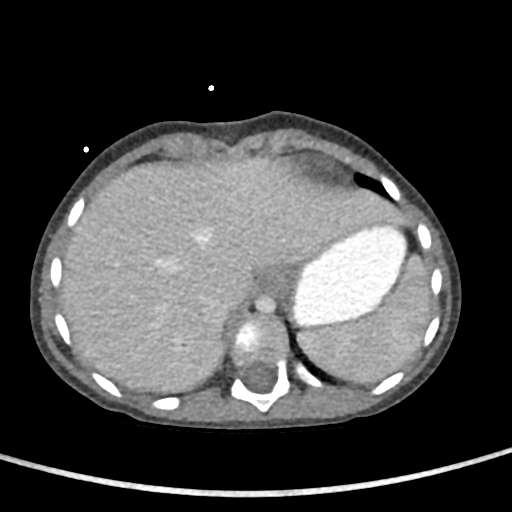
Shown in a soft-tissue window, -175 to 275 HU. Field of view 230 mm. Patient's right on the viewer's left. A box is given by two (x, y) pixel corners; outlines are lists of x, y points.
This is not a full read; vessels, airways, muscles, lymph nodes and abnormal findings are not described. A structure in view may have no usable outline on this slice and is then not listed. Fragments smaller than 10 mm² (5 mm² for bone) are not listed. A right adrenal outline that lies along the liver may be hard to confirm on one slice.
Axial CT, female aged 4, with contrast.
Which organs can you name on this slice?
Spinal canal, left lung, heart, esophagus, liver, spleen and stomach.
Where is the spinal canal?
At (242, 363)-(277, 393).
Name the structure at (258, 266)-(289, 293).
Esophagus.
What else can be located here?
- Left lung: (357, 176)-(377, 189)
- Heart: (293, 153)-(350, 184)
- Liver: outline (262, 155) (287, 157) (307, 177) (322, 184) (370, 190) (411, 222) (375, 220) (362, 223) (337, 234) (302, 257) (261, 267) (247, 292) (229, 313) (223, 352) (217, 367) (205, 381) (194, 387) (171, 392) (138, 392) (97, 371) (83, 356) (66, 321) (62, 281) (74, 232) (98, 193) (119, 174) (147, 164)
- Spleen: outline (414, 253) (420, 257) (427, 271) (432, 303) (417, 349) (403, 368) (381, 381) (359, 382) (326, 370) (306, 354) (297, 340) (298, 332) (346, 326) (374, 314) (398, 287)
- Stomach: outline (382, 222) (397, 224) (407, 241) (400, 277) (383, 303) (356, 321) (317, 327) (296, 325) (287, 309) (296, 266) (342, 234) (366, 224)
- Bones: (50, 259)-(61, 285); (55, 315)-(69, 342); (68, 199)-(83, 225); (94, 374)-(119, 395); (154, 398)-(178, 409); outline (281, 360) (285, 364) (285, 373) (289, 386) (287, 391) (278, 397) (266, 410) (262, 411) (251, 402) (239, 399) (232, 394) (232, 386) (236, 380) (239, 380) (244, 387) (250, 392) (256, 394) (270, 393) (278, 380) (278, 362); (236, 324)-(259, 350); (298, 366)-(319, 386); (374, 373)-(402, 393); (382, 178)-(399, 199); (418, 225)-(430, 247); (424, 318)-(438, 344); (431, 270)-(441, 293)
- Skin surface: outline (269, 112) (301, 114) (354, 134) (383, 156) (431, 207) (453, 249) (461, 288) (457, 326) (443, 358) (416, 390) (391, 407) (322, 427) (249, 433) (183, 431) (150, 425) (91, 401) (51, 368) (36, 343) (30, 320) (34, 259) (57, 206) (99, 153) (135, 130) (166, 121) (221, 122)